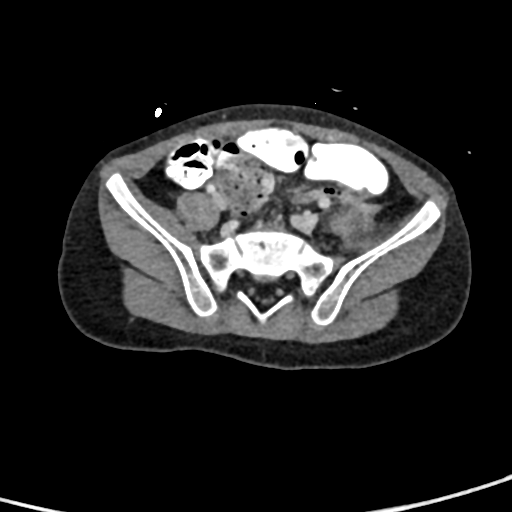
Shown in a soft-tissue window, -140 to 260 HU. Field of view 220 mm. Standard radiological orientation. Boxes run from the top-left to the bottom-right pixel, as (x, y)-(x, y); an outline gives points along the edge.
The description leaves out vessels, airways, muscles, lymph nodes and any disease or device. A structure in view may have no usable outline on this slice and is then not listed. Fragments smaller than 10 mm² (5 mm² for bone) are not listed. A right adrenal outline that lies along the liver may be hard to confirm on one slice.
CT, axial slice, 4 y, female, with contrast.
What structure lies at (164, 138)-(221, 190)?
Small intestine.
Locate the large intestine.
Outline (264, 127) (285, 128) (300, 134) (310, 152) (314, 143) (343, 142) (361, 146) (385, 167) (387, 186) (379, 195) (367, 197) (356, 205) (325, 195) (310, 202) (293, 203) (290, 199) (296, 193) (335, 184) (332, 180) (307, 178) (303, 173) (304, 163) (293, 173) (273, 172) (273, 192) (252, 220) (231, 218) (215, 181) (218, 154) (227, 141) (244, 131); 18.3 cm².
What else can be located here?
Bones: outline (116, 173) (120, 175) (132, 196) (149, 216) (171, 236) (191, 250) (199, 274) (216, 305) (211, 314) (202, 316) (193, 309) (187, 298) (178, 266) (169, 250) (149, 230) (135, 220) (113, 196) (106, 183); outline (251, 232) (280, 232) (295, 236) (316, 253) (331, 259) (331, 271) (309, 295) (302, 288) (301, 276) (291, 269) (279, 275) (269, 275) (236, 268) (229, 274) (225, 286) (221, 289) (201, 260) (201, 247) (218, 244) (229, 237) (234, 241) (238, 235); outline (238, 292) (241, 292) (245, 295) (260, 314) (266, 313) (286, 296) (290, 296) (291, 300) (280, 306) (262, 321) (238, 297); outline (428, 201) (433, 202) (440, 213) (433, 223) (420, 234) (389, 249) (369, 263) (351, 283) (333, 319) (324, 325) (316, 323) (312, 317) (312, 311) (320, 297) (333, 283) (341, 268) (391, 238)
Skin surface: outline (259, 103) (307, 106) (358, 122) (424, 158) (449, 181) (469, 238) (471, 283) (465, 308) (444, 337) (424, 349) (370, 367) (274, 369) (200, 351) (156, 353) (118, 349) (91, 339) (74, 324) (60, 295) (58, 260) (70, 209) (90, 171) (111, 150) (159, 128) (211, 110)